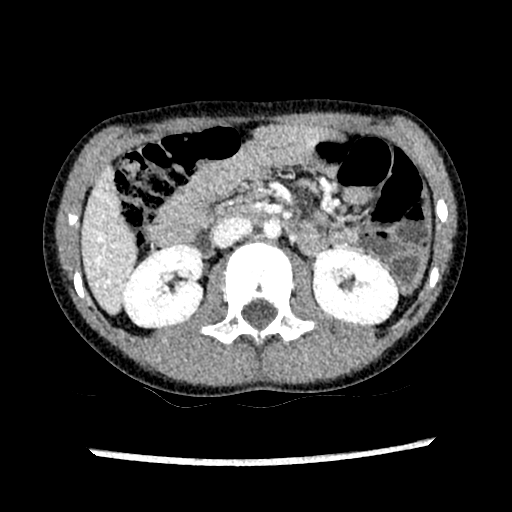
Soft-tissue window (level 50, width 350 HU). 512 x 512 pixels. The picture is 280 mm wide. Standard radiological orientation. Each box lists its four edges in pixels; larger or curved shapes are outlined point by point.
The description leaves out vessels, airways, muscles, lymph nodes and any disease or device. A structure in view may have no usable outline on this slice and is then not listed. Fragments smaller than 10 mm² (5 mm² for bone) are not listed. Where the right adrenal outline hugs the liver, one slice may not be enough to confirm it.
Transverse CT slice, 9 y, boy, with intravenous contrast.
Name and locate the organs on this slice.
| Label | Position |
|---|---|
| Liver | outline (106, 166) (111, 174) (115, 205) (134, 249) (133, 264) (119, 298) (121, 309) (115, 315) (102, 307) (89, 285) (81, 245) (84, 215) (96, 183) |
| Large intestine | outline (220, 124) (233, 126) (240, 132) (240, 149) (227, 159) (204, 161) (195, 174) (157, 208) (143, 244) (137, 246) (118, 207) (112, 172) (114, 161) (124, 152) (165, 134); outline (428, 235) (430, 236) (431, 245) (427, 266) (418, 286) (411, 294) (409, 294) (406, 291) (420, 271) (422, 264) (422, 245) (425, 237) |
| Right kidney | outline (176, 244) (189, 244) (201, 255) (202, 272) (197, 279) (203, 291) (201, 301) (193, 314) (183, 322) (161, 327) (139, 326) (130, 318) (122, 304) (124, 288) (140, 263) (155, 252) |
| Small intestine | outline (284, 122) (314, 124) (352, 135) (381, 136) (399, 145) (416, 163) (429, 192) (432, 220) (421, 240) (419, 269) (403, 292) (391, 273) (366, 253) (347, 247) (328, 247) (307, 255) (296, 247) (294, 240) (286, 234) (285, 226) (310, 210) (308, 197) (292, 183) (309, 171) (304, 168) (287, 168) (271, 176) (265, 199) (245, 199) (215, 208) (185, 241) (150, 248) (147, 235) (158, 212) (196, 175) (204, 162) (229, 160) (242, 149) (258, 125) |
| Duodenum | outline (235, 205) (252, 206) (267, 214) (278, 215) (285, 222) (282, 223) (276, 219) (268, 217) (261, 222) (256, 223) (243, 215) (231, 215) (224, 219) (214, 229) (212, 234) (213, 253) (210, 257) (203, 257) (200, 251) (189, 242) (190, 237) (194, 231) (215, 211) (221, 208) |
| Spinal canal | left=241, top=298, right=278, bottom=328 |
| Left kidney | outline (331, 249) (350, 250) (368, 256) (390, 275) (398, 296) (392, 311) (384, 320) (372, 324) (344, 321) (330, 315) (319, 305) (313, 287) (314, 263) (321, 252) |
| Bones | left=68, top=214, right=77, bottom=224; left=74, top=272, right=84, bottom=297; outline (257, 242) (277, 248) (288, 259) (293, 284) (289, 296) (290, 311) (300, 320) (313, 322) (314, 326) (293, 339) (285, 340) (277, 332) (262, 337) (260, 332) (275, 319) (278, 309) (266, 298) (257, 296) (245, 303) (240, 311) (242, 318) (257, 331) (257, 339) (251, 334) (241, 333) (231, 342) (224, 343) (203, 333) (202, 328) (218, 324) (226, 318) (228, 302) (225, 272) (228, 262) (237, 249); left=429, top=268, right=438, bottom=286; left=436, top=200, right=447, bottom=221 |
| Skin surface | outline (310, 98) (400, 108) (426, 124) (448, 153) (465, 199) (467, 237) (457, 283) (439, 317) (410, 350) (383, 371) (354, 385) (320, 394) (254, 391) (225, 397) (187, 397) (147, 387) (116, 368) (72, 326) (56, 300) (46, 272) (42, 242) (44, 215) (56, 176) (70, 151) (94, 126) (127, 112) (203, 100) |